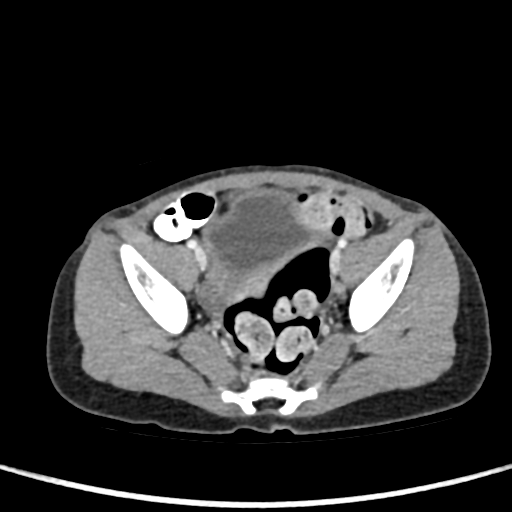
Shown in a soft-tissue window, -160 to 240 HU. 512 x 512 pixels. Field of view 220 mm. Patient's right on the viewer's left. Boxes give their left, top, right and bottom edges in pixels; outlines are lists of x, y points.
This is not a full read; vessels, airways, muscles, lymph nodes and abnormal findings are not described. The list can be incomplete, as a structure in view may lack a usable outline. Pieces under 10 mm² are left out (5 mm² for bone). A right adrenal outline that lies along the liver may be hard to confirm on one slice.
Axial CT image, 3 y, girl, contrast given.
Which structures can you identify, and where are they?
Large intestine at outline (259, 185) (268, 185) (287, 189) (318, 187) (342, 192) (366, 202) (372, 208) (376, 217) (376, 223) (368, 233) (357, 238) (341, 238) (331, 248) (328, 263) (329, 271) (333, 280) (333, 292) (325, 307) (323, 324) (315, 344) (300, 370) (291, 377) (266, 377) (252, 375) (246, 372) (240, 365) (224, 332) (221, 312) (223, 305) (235, 292) (314, 245) (319, 240) (319, 236) (308, 226) (292, 198) (286, 192) (274, 187) (257, 187) (247, 189) (236, 194) (231, 199) (228, 204) (228, 208) (224, 213) (219, 215) (217, 214) (217, 205) (212, 216) (204, 224) (193, 229) (189, 237) (179, 241) (170, 242) (163, 240) (155, 233) (152, 227) (157, 214) (165, 206) (186, 192) (201, 191) (210, 193) (213, 194) (217, 200) (220, 194) (228, 190). The urinary bladder is at outline (257, 189) (272, 189) (285, 194) (317, 239) (245, 283) (229, 287) (217, 274) (200, 232) (204, 226) (227, 213) (237, 196). Gonad (ovary) at left=198, top=278, right=226, bottom=314. Bones: outline (126, 245) (133, 248) (184, 298) (187, 319) (180, 331) (171, 332) (161, 326) (137, 298) (122, 263) (121, 249); outline (265, 378) (282, 380) (290, 388) (298, 392) (313, 389) (315, 391) (315, 396) (311, 399) (303, 401) (295, 409) (288, 413) (282, 410) (283, 400) (272, 395) (257, 399) (253, 403) (253, 409) (250, 412) (245, 411) (234, 402) (225, 400) (223, 397) (226, 392) (244, 392) (254, 381); outline (404, 241) (409, 241) (412, 244) (413, 252) (407, 278) (399, 294) (374, 324) (364, 330) (355, 328) (350, 318) (350, 302) (354, 291). The skin surface is at outline (248, 164) (305, 164) (336, 170) (419, 203) (451, 231) (473, 263) (489, 318) (489, 365) (483, 382) (468, 400) (427, 417) (351, 431) (319, 435) (198, 435) (100, 417) (79, 409) (60, 394) (50, 377) (46, 359) (50, 304) (60, 271) (92, 225) (107, 212) (163, 188) (206, 172).